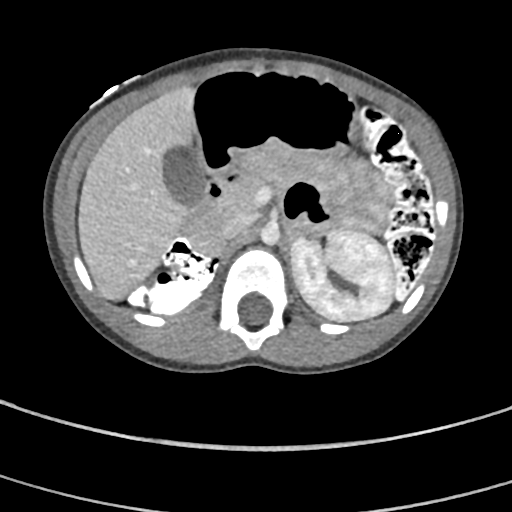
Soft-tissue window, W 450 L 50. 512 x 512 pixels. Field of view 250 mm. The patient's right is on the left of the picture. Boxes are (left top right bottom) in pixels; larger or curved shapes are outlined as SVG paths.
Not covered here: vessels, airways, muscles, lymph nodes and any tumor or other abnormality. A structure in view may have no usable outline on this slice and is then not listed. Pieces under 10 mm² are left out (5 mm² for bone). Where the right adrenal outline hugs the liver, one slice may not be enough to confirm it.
Axial CT, male, 4 years old, contrast given.
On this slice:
[{"structure": "spinal canal", "location": ["outline M252 292H257L265 296L268 299L271 306L269 316L258 325L247 323L241 317L239 312L240 301L246 294Z"]},
{"structure": "liver", "location": ["outline M184 87L192 89L188 104L192 141L170 144L160 158L163 187L184 210L179 221V233L157 263L123 298L110 301L98 291L80 242L78 216L84 179L101 145L120 122L146 104Z"]},
{"structure": "gallbladder", "location": ["outline M178 143L188 144L192 148L202 172L203 191L200 200L194 206H185L179 203L171 195L163 180V154L169 147Z"]},
{"structure": "stomach", "location": ["outline M233 69L298 72L345 89L355 100L359 113L360 134L356 145L344 151L320 153L289 150L271 143L249 151H236L224 173L208 174L197 151L191 99L200 80Z"]},
{"structure": "pancreas", "location": ["outline M249 175L258 176L263 179L266 183L260 186L255 192L251 202L252 208L250 210H245L237 203L235 199L234 187L240 180Z"]},
{"structure": "duodenum", "location": ["outline M236 169L240 170L243 176L231 187L233 202L223 210V221L219 228L225 246L217 255H206L198 251L182 233V219L200 203L204 196L206 182L210 178L222 176Z"]},
{"structure": "small intestine", "location": ["outline M271 145L285 152L308 155L354 152L368 161L383 175L395 195L386 214L382 234L341 226L318 237L305 233L291 235L284 225L273 185L258 173L246 174L240 167L230 169L237 154L263 150Z"]},
{"structure": "large intestine", "location": ["outline M177 238H184L202 256L220 259L212 280L194 300L173 313H159L129 303L127 301L129 294L159 263Z", "outline M365 104L376 107L403 127L408 144L425 169L431 189L435 222L433 250L412 290L402 301L396 299L395 267L384 239L386 222L397 195L384 173L372 162L370 154L360 147V112Z"]},
{"structure": "left kidney", "location": ["outline M337 229L364 232L388 254L395 287L393 299L382 313L366 319L338 322L320 315L303 298L291 266L292 242L303 235L325 246L327 235Z"]},
{"structure": "skeleton", "location": ["(74 257 92 290)", "(134 314 164 326)", "outline M250 250H262L278 261L283 273L287 301L281 313L283 326L276 334L267 337L257 349H250L237 334L220 327L222 294L228 273L235 261Z with a hole M254 290L271 301L273 313L267 326L258 332H248L238 324L237 303L244 294Z", "(321 323 348 334)", "(402 285 423 313)", "(436 201 447 225)"]},
{"structure": "outer skin contour", "location": ["outline M222 48L295 50L353 66L418 103L435 120L449 144L463 201L461 241L455 265L439 299L424 320L398 345L372 361L316 374L286 373L260 367L186 373L155 367L126 353L96 331L77 309L54 269L44 231V188L56 151L72 126L115 85L175 60Z"]}]